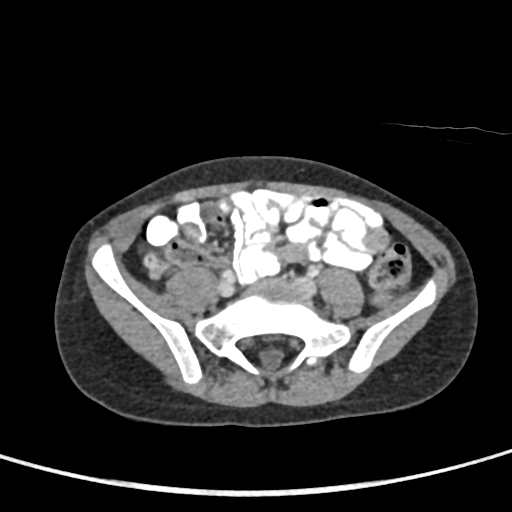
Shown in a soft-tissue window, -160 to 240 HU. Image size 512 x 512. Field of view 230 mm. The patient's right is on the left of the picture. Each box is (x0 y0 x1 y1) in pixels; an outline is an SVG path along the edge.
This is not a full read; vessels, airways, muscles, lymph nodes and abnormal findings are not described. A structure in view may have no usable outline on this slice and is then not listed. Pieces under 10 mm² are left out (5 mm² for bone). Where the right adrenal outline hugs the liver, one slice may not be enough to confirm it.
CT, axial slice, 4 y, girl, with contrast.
Anatomy:
Small intestine at outline M251 188L338 195L376 209L384 217V222L364 231L358 240L363 247L375 253L371 264L364 271L355 272L316 262L293 266L241 286L231 268L175 267L164 255L146 245L145 229L152 217L168 214L185 202Z. Large intestine at (143 252 168 272); outline M381 226L393 229L408 243L412 277L408 289L401 296L384 305L374 306L366 303V296L370 291L368 273L378 257V253L363 245L360 240L366 232Z. Bones at outline M103 246L110 248L119 274L137 299L160 317L181 326L201 372L200 377L195 382L190 383L184 379L168 343L157 327L139 309L111 287L98 273L93 265V259L97 251Z; outline M251 296L273 304L304 306L320 319L344 326L349 337L330 353L320 355L312 362L306 358L295 366L305 346L297 335L276 332L242 337L235 342V346L255 369L251 372L230 358L212 351L196 333L200 321Z; outline M430 282L435 287L433 300L428 305L410 314L389 331L375 351L367 368L362 371L353 370L350 367V362L365 333L375 324L389 318L407 306Z. Skin surface: outline M250 155L297 157L343 169L423 210L455 237L473 274L477 323L463 366L435 396L410 409L386 415L273 429L237 426L186 429L126 419L101 406L76 386L58 350L54 312L64 261L79 230L111 204L175 170L216 158Z.